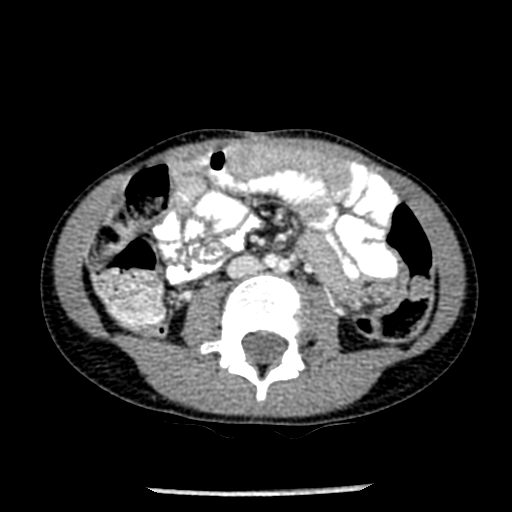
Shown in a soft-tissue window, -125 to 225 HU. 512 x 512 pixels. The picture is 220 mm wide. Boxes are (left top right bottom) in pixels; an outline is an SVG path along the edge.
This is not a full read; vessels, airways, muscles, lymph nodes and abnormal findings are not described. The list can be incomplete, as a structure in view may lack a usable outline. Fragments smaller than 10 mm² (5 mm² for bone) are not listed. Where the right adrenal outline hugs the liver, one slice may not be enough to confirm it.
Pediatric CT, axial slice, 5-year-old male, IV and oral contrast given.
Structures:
| Label | Position |
|---|---|
| Large intestine | outline M156 158L171 161L173 190L169 208L151 224L150 234L164 270V287L189 294L187 302L172 314L166 335L160 338L141 336L124 328L104 305L85 266L98 227L114 194L135 168Z; outline M400 200H405L419 217L435 257L431 311L421 333L408 342L362 334L352 319L351 307V297L363 282L394 283L400 276V257L386 242L391 211Z; 33.2 cm² |
| Small intestine | outline M248 143L285 144L316 150L363 164L379 173L398 197L389 209L383 234L386 249L397 260L398 275L382 278L360 274L348 296V304L344 303L325 285L300 252L296 241L302 228L300 218L271 195L248 194L241 201L258 213L267 227L252 229L242 240L246 249L219 268L186 284L169 286L166 264L156 247L152 226L172 209L175 163L227 146Z; 44.6 cm² |
| Bones | outline M255 274L272 276L289 283L298 294L299 307L292 317L298 326L294 338L303 364L296 377L271 382L262 400L256 397L257 386L254 383L220 365L219 353L201 351L203 344L222 334V317L230 294Z with a hole M257 329L274 331L290 343L282 362L263 381L256 377L254 369L244 360L241 346L242 337L248 331Z |
| Skin surface | outline M296 128L341 136L403 168L425 183L453 214L469 244L478 282L473 326L453 363L431 384L405 401L355 421L325 426L229 425L195 421L128 403L104 391L77 371L50 335L40 295L46 245L70 203L101 175L177 134L201 129Z |